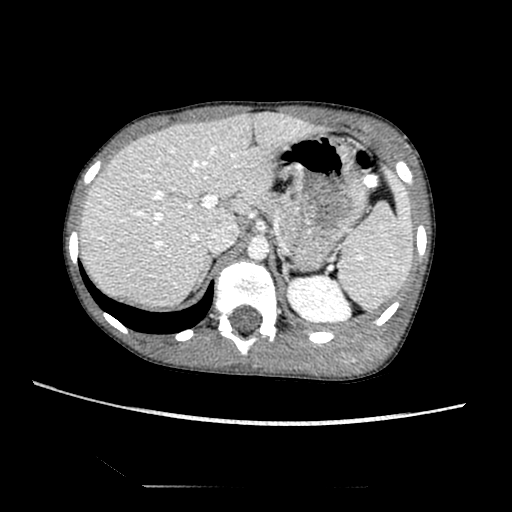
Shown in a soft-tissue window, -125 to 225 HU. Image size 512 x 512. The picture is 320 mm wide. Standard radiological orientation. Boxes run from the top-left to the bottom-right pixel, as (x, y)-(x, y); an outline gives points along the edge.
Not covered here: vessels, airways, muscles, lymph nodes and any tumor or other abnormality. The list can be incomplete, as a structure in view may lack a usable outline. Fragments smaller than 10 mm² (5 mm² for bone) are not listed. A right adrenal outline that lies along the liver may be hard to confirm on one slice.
Pediatric CT, axial slice, male aged 10.
Anatomy:
The vertebral canal is at (231, 305)-(260, 331). The right lung is at outline (85, 279) (110, 300) (144, 312) (153, 312) (156, 314) (181, 312) (195, 306) (208, 291) (211, 294) (211, 302) (205, 314) (190, 327) (170, 333) (139, 331) (125, 325) (112, 314) (105, 311) (92, 296) (85, 283). Liver: outline (264, 111) (330, 128) (302, 135) (282, 147) (271, 161) (271, 186) (254, 202) (249, 203) (243, 197) (229, 199) (211, 192) (201, 192) (197, 196) (199, 204) (220, 208) (236, 218) (222, 221) (209, 231) (205, 258) (185, 298) (173, 307) (157, 308) (121, 299) (99, 287) (81, 259) (79, 227) (88, 189) (109, 161) (126, 145) (152, 132) (181, 124); outline (382, 164) (385, 165) (397, 177) (407, 192) (410, 199) (412, 216) (412, 263) (403, 284) (397, 294) (393, 297) (391, 296) (396, 290) (405, 269) (406, 243) (398, 219) (397, 204) (384, 173). Spleen: outline (379, 202) (385, 203) (395, 217) (403, 240) (404, 259) (401, 274) (392, 291) (375, 309) (369, 311) (346, 291) (340, 281) (341, 245). Stomach at outline (315, 134) (329, 134) (347, 145) (365, 185) (368, 205) (355, 226) (327, 258) (315, 270) (305, 271) (299, 268) (292, 254) (306, 221) (305, 206) (292, 176) (278, 177) (277, 159) (292, 143). The pancreas is at outline (267, 192) (283, 194) (296, 200) (301, 205) (303, 211) (303, 222) (295, 238) (289, 245) (286, 243) (280, 230) (280, 213) (275, 210) (270, 214) (266, 214) (258, 206) (258, 200). Large bowel: outline (356, 146) (364, 148) (375, 158) (376, 170) (381, 177) (380, 188) (373, 191) (370, 191) (368, 189) (364, 176) (354, 157) (353, 149). Right adrenal: outline (209, 254) (214, 254) (213, 261) (203, 283) (192, 293) (196, 280). The left adrenal is at outline (277, 249) (291, 264) (297, 268) (297, 270) (294, 270) (291, 267) (289, 268) (289, 279) (286, 282) (281, 272) (281, 259). The left kidney is at (286, 275)-(351, 322). The bone is at (69, 232)-(78, 262); (84, 162)-(99, 183); outline (104, 313) (108, 314) (117, 320) (126, 329) (127, 332) (124, 333) (113, 326) (104, 317); (176, 330)-(193, 341); outline (240, 262) (261, 266) (269, 274) (274, 287) (276, 308) (273, 324) (275, 332) (272, 340) (268, 335) (260, 332) (263, 317) (254, 306) (241, 303) (225, 314) (233, 335) (243, 341) (254, 338) (245, 353) (242, 353) (233, 340) (222, 335) (218, 328) (223, 313) (216, 305) (219, 297) (218, 282) (221, 272) (232, 264); (309, 331)-(333, 344); (376, 302)-(398, 325); (396, 162)-(411, 182); (416, 226)-(426, 255). Body surface (skin): outline (217, 100) (310, 100) (361, 108) (394, 124) (417, 151) (433, 199) (433, 258) (421, 301) (403, 344) (394, 358) (371, 377) (349, 383) (313, 383) (255, 376) (219, 377) (165, 369) (136, 356) (113, 339) (95, 322) (78, 297) (64, 260) (62, 234) (70, 194) (84, 165) (116, 132) (140, 116).